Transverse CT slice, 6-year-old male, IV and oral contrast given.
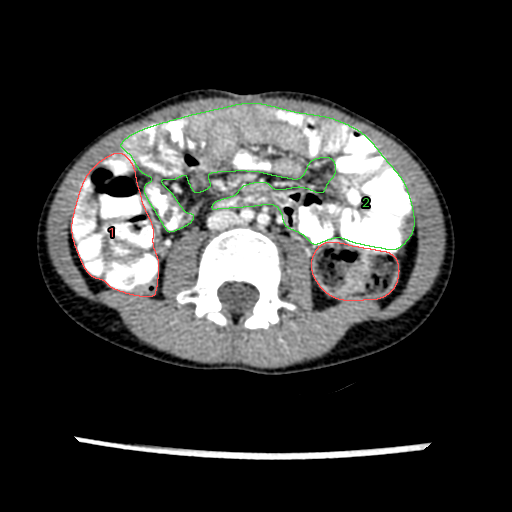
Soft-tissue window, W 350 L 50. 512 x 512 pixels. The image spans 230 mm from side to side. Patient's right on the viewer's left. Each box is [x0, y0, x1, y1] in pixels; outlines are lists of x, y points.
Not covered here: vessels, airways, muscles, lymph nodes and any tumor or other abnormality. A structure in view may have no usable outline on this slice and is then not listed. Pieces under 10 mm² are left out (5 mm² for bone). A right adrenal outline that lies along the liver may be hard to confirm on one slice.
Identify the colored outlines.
1: large intestine
2: small intestine
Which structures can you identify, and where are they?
The small intestine is at outline 241,103 261,103 333,118 364,134 407,188 414,226 405,243 396,249 385,249 335,237 313,244 285,226 280,211 272,204 211,207 215,201 232,196 243,185 253,182 266,182 275,189 299,186 322,192 335,172 334,162 328,157 312,160 297,179 258,171 212,172 208,175 210,186 200,192 192,190 185,175 163,179 162,183 182,208 193,214 187,225 167,231 144,193 144,186 151,178 138,169 120,144 144,128. The large intestine is at outline 113,153 124,154 132,163 141,200 152,224 153,247 158,259 157,286 152,296 125,293 91,276 84,268 72,238 72,217 82,183 99,161; outline 325,242 339,242 392,254 397,260 399,270 394,288 377,299 343,300 329,295 319,286 311,270 312,256 318,246. Skeleton: outline 238,228 260,233 273,243 280,272 277,297 281,302 294,306 293,309 280,306 276,310 278,320 266,328 245,326 246,320 253,315 260,293 252,283 245,280 226,280 217,288 216,295 221,304 219,313 226,321 223,325 209,319 206,313 198,316 193,301 180,303 177,299 185,291 190,291 184,297 195,298 199,295 194,288 207,246 220,234. The outer skin contour is at outline 202,89 238,93 293,91 319,96 381,126 415,152 441,190 454,237 453,262 447,284 436,306 419,327 397,343 359,359 297,373 270,375 233,369 189,368 158,361 94,335 65,313 46,286 37,249 40,215 55,181 70,161 107,129 162,100.